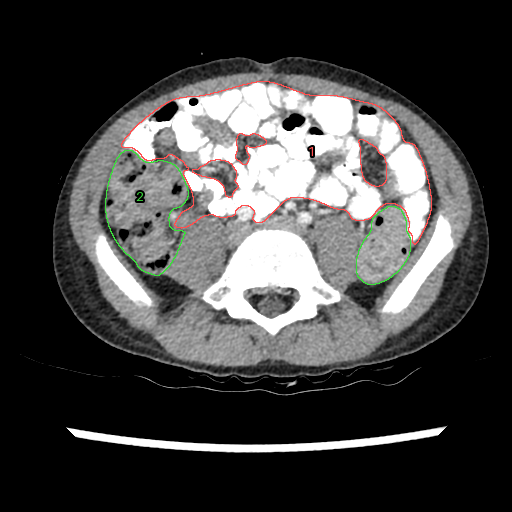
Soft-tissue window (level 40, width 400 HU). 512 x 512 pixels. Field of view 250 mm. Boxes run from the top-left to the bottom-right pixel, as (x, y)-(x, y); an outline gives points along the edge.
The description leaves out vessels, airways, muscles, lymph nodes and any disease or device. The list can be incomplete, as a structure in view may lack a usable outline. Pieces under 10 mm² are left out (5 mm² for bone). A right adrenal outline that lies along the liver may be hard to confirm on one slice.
Axial CT, 8 y, boy, with intravenous contrast.
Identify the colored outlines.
1: small intestine
2: large intestine
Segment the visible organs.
- Large intestine: outline (124, 150) (132, 150) (146, 162) (163, 160) (174, 164) (187, 186) (187, 199) (174, 208) (168, 218) (173, 229) (185, 233) (172, 262) (159, 275) (141, 270) (118, 245) (108, 226) (105, 212) (107, 185) (116, 158); outline (387, 206) (395, 206) (401, 209) (405, 217) (406, 230) (410, 237) (409, 255) (401, 268) (391, 277) (379, 283) (367, 284) (357, 276) (356, 257) (363, 240) (371, 229) (372, 218)
- Small intestine: outline (256, 81) (274, 82) (310, 95) (337, 95) (372, 103) (395, 120) (403, 139) (414, 144) (419, 152) (431, 195) (430, 214) (415, 244) (408, 231) (405, 211) (394, 203) (384, 204) (368, 219) (355, 220) (343, 209) (308, 198) (291, 197) (262, 222) (255, 222) (252, 219) (254, 211) (242, 205) (232, 216) (209, 214) (186, 227) (174, 225) (180, 213) (193, 204) (191, 190) (183, 175) (188, 168) (171, 154) (146, 160) (133, 148) (122, 147) (122, 141) (146, 116) (172, 99) (209, 94) with a hole (240, 133) (254, 133) (266, 141) (255, 147) (245, 146) (249, 156) (245, 164) (235, 157) (236, 139) with a hole (360, 139) (374, 146) (385, 159) (386, 179) (381, 185) (370, 184) (362, 175) with a hole (216, 159) (227, 161) (236, 171) (234, 180) (238, 186) (229, 197) (218, 180) (192, 171)
- Bones: outline (101, 235) (105, 238) (110, 249) (119, 262) (146, 293) (151, 301) (149, 305) (141, 301) (136, 302) (129, 298) (110, 278) (101, 266) (96, 254) (96, 243) (98, 237); outline (262, 230) (284, 230) (297, 235) (307, 246) (321, 278) (339, 293) (340, 298) (327, 304) (318, 303) (314, 316) (288, 323) (274, 334) (249, 318) (232, 317) (225, 307) (218, 309) (203, 298) (204, 292) (222, 277) (242, 242) with a hole (268, 284) (293, 287) (300, 298) (289, 311) (267, 318) (258, 313) (242, 293) (245, 289); outline (440, 215) (447, 220) (450, 226) (450, 236) (453, 243) (452, 248) (427, 275) (411, 301) (403, 309) (395, 313) (383, 311) (384, 306) (396, 288) (424, 252) (433, 235)
- Skin surface: outline (298, 57) (336, 64) (381, 82) (429, 115) (461, 150) (479, 186) (488, 234) (485, 275) (467, 313) (443, 336) (409, 355) (362, 369) (297, 380) (207, 377) (122, 351) (95, 336) (66, 303) (58, 285) (52, 254) (58, 197) (83, 146) (123, 105) (174, 72) (225, 58) (270, 61)